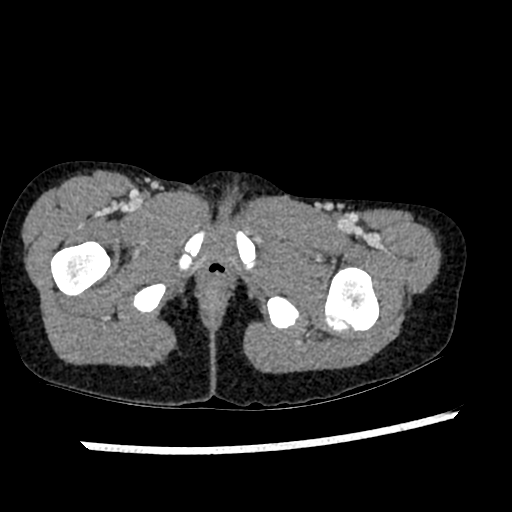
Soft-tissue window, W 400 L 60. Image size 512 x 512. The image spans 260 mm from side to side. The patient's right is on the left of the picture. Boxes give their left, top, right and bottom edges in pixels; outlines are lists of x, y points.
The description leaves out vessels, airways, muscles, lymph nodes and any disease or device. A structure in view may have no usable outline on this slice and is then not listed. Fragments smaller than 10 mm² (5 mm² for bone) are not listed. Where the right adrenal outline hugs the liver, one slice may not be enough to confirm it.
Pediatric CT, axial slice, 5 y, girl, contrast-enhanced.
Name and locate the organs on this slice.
Right proximal femur: left=51, top=241, right=111, bottom=295
Left proximal femur: outline (350, 267) (358, 268) (369, 275) (372, 290) (379, 305) (377, 319) (369, 328) (362, 331) (335, 330) (325, 320) (325, 304) (331, 281) (339, 271)
Other bones: left=133, top=284, right=165, bottom=312; left=179, top=254, right=191, bottom=269; left=184, top=232, right=203, bottom=256; left=236, top=232, right=255, bottom=268; left=267, top=296, right=298, bottom=328
Outer skin contour: outline (72, 161) (128, 164) (179, 181) (216, 171) (238, 171) (260, 176) (300, 196) (399, 202) (438, 210) (459, 228) (466, 248) (465, 269) (451, 336) (437, 357) (406, 375) (355, 389) (334, 399) (297, 406) (243, 407) (210, 401) (181, 407) (147, 407) (91, 397) (51, 385) (38, 377) (24, 361) (1, 300) (1, 225) (22, 191) (37, 175) (52, 166)